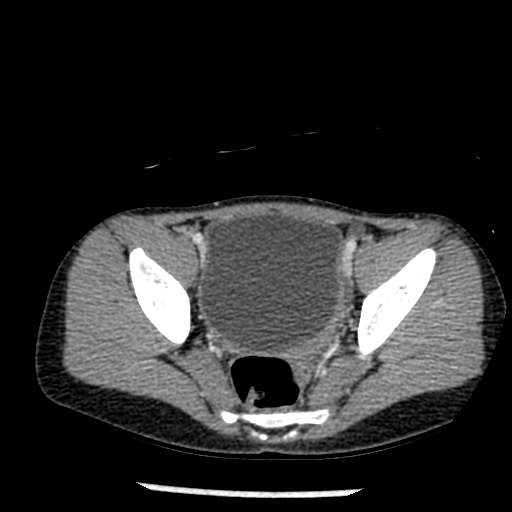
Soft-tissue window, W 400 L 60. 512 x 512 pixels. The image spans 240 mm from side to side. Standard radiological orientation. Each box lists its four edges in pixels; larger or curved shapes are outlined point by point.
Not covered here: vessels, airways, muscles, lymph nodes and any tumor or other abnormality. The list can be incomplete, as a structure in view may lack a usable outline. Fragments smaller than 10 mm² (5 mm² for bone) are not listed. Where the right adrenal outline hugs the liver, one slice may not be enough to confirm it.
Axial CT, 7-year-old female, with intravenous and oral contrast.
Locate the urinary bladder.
Outline (254, 214) (290, 215) (322, 222) (338, 228) (342, 235) (333, 314) (319, 334) (296, 347) (265, 351) (232, 345) (210, 329) (201, 310) (200, 291) (208, 260) (206, 225).
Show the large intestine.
Outline (342, 279) (345, 282) (350, 299) (350, 306) (346, 320) (341, 331) (314, 368) (308, 383) (303, 385) (298, 379) (292, 353) (296, 350) (311, 345) (331, 326) (340, 308); left=350, top=223, right=365, bottom=232.
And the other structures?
- Rectum: outline (242, 354) (265, 354) (289, 359) (294, 377) (302, 388) (299, 402) (294, 407) (283, 410) (254, 410) (242, 406) (236, 399) (229, 376) (230, 361)
- Bones: outline (138, 247) (180, 284) (189, 299) (190, 327) (181, 343) (175, 343) (161, 333) (146, 316) (137, 300) (130, 273) (129, 258) (130, 253); left=221, top=411, right=238, bottom=423; left=242, top=410, right=328, bottom=426; outline (424, 249) (431, 249) (435, 253) (435, 261) (421, 295) (385, 340) (361, 357) (357, 328) (363, 301) (373, 290) (395, 275)
- Skin surface: outline (262, 194) (311, 197) (376, 212) (437, 214) (460, 225) (479, 244) (501, 285) (505, 310) (493, 349) (479, 379) (447, 422) (409, 439) (351, 453) (225, 456) (139, 437) (67, 409) (45, 394) (35, 369) (38, 327) (56, 269) (84, 233) (103, 219) (132, 208) (189, 206)